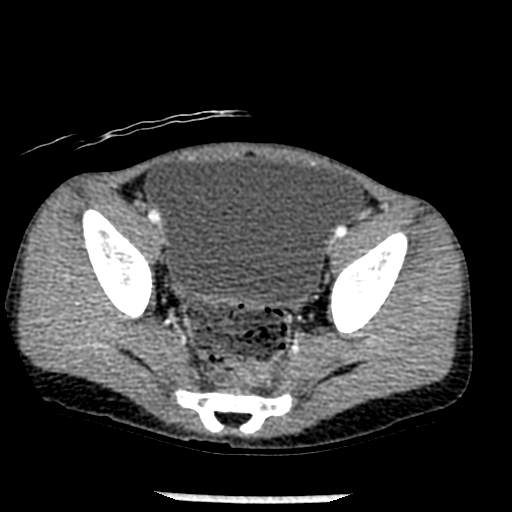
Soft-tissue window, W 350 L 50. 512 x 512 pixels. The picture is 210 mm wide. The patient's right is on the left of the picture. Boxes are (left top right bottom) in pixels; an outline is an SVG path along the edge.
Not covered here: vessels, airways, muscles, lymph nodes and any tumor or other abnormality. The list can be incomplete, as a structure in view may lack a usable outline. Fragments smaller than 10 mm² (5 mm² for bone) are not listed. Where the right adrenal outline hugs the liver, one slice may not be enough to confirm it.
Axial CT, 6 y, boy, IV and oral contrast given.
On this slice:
Bladder: outline M224 157L329 168L360 183L361 206L352 219L338 223L327 234L319 283L304 300L281 306H256L238 300H194L183 297L174 285L160 220L146 195V175L152 167L162 163Z
Large bowel: outline M184 302H234L251 308L284 310L291 324V339L270 367L267 381L257 385L256 369L242 359L211 363L202 361L193 351L186 335L181 314Z
Rectum: (206 361 254 386)
Bone: outline M88 210H94L103 216L147 262L152 286L148 302L138 316L132 317L120 310L108 297L98 280L84 237L83 218Z; outline M179 390L199 394L221 393L234 396H257L265 399H274L287 394L291 398V404L289 409L283 414L266 417L260 427L251 433H246L240 429L241 426L251 419V413L214 410L213 415L222 428L218 431H211L204 425L199 414L194 409L184 407L178 402L176 392Z; outline M396 233H401L405 237L406 249L391 289L366 323L351 332H341L334 322L331 310V296L336 280L350 264Z
Body surface (skin): outline M229 139L279 142L321 152L388 186L424 200L440 213L463 252L471 294L472 368L469 380L457 399L433 413L347 441L302 449L243 450L176 440L72 411L54 403L41 392L22 359L3 305L18 247L38 207L57 186L76 174L120 168L187 144Z